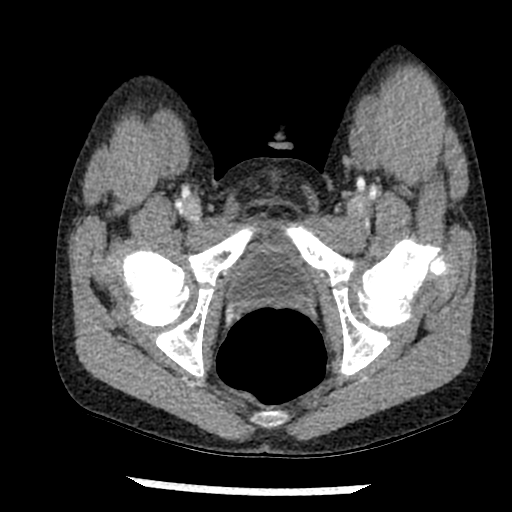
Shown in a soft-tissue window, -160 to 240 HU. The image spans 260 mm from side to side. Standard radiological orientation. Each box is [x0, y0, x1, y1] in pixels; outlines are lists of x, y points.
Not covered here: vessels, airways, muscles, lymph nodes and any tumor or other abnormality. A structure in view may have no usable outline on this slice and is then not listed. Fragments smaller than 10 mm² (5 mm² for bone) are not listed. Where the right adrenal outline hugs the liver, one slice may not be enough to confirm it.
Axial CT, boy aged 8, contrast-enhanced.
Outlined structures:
Urinary bladder at outline 271,238 285,240 295,251 315,293 315,302 312,305 264,302 237,306 229,301 229,287 238,267 259,244; 11.1 cm². Rectum at outline 264,305 288,305 305,311 320,327 328,349 328,371 324,380 299,399 275,408 256,405 229,390 218,379 214,369 216,348 228,327 246,311; 23.8 cm². Right femoral head: outline 141,251 157,254 179,267 183,272 183,282 188,288 187,300 178,316 163,325 151,325 141,321 133,314 130,307 134,299 126,283 124,262 129,255; 9.5 cm². The left femoral head is at outline 401,241 438,247 436,257 443,261 445,269 436,274 428,267 423,283 409,299 410,315 396,325 381,325 362,312 358,292 366,294 363,286 364,273 382,261; 11.3 cm². The other bones are at outline 203,289 210,289 212,293 207,307 201,339 203,371 201,374 195,375 167,355 157,345 156,340 162,333 173,329 191,316 197,304 198,293; outline 245,229 250,232 250,236 236,260 230,266 222,269 217,274 213,284 206,281 199,281 196,278 190,264 190,257 219,244 239,231; [254, 409, 287, 427]; outline 298,227 308,231 324,245 352,263 352,269 349,276 345,280 333,284 330,280 329,274 325,270 314,267 305,260 288,233 289,229; outline 343,288 347,291 347,301 352,315 360,323 384,334 388,340 387,345 368,364 351,374 346,374 342,371 344,339 338,306 334,296 336,290. Skin surface: outline 392,48 405,50 417,58 456,98 469,123 482,179 491,242 493,336 487,362 461,406 441,421 356,451 324,457 285,458 218,455 177,446 108,421 77,403 60,377 53,349 56,243 72,169 90,126 109,95 136,77 161,80 189,107 215,161 222,167 262,156 279,147 305,162 317,163 328,151 358,80 378,55.